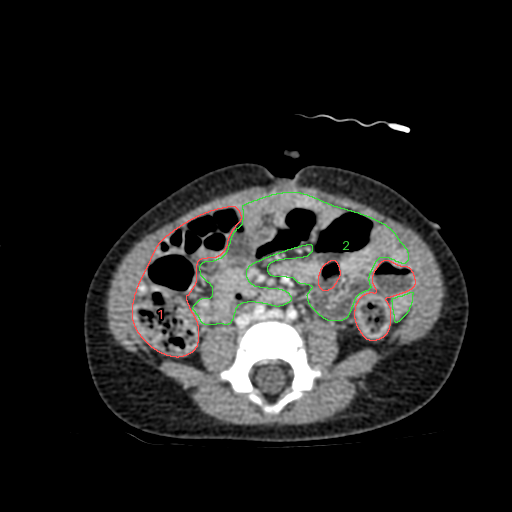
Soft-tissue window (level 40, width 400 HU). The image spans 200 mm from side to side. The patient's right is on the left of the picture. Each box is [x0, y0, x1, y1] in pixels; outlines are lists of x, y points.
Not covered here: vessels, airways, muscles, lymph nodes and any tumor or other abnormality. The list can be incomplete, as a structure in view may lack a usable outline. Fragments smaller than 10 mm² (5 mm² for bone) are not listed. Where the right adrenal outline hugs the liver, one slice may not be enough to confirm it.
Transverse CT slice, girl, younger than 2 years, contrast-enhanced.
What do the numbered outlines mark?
1: large bowel
2: small bowel
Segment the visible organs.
Large bowel at outline 227,206 235,206 241,219 220,255 197,262 196,282 186,296 198,325 197,346 192,352 178,357 161,353 140,336 132,320 132,303 138,283 156,246 166,235 200,214; [318, 260, 340, 290]; outline 383,260 389,260 398,265 409,267 413,272 415,284 411,289 385,299 390,307 389,329 383,337 369,340 358,329 354,318 354,310 358,299 362,295 376,291 372,283 372,275 378,264; area 17.7 cm². Small bowel: outline 282,192 307,194 385,224 407,249 408,260 401,263 380,257 369,274 371,287 355,298 348,316 342,320 327,320 308,303 306,295 312,287 310,285 299,283 292,277 268,273 270,262 306,256 312,246 307,244 288,249 253,263 246,270 246,276 255,286 285,290 291,296 289,302 279,306 243,302 235,309 230,323 202,323 192,307 199,299 209,298 212,287 200,275 200,264 220,258 226,252 233,232 242,223 242,205; [391, 292, 413, 322]; area 25.6 cm². Bone at outline 268,321 275,321 292,329 302,342 301,347 305,352 308,366 320,373 313,378 308,390 302,390 299,397 287,402 277,412 264,410 252,401 246,392 236,391 231,382 221,376 222,372 234,364 240,341 249,334 252,326 with a hole 267,358 281,358 289,362 294,371 293,391 272,407 267,406 256,394 247,376 254,362. The body surface (skin) is at outline 243,162 260,164 282,176 289,176 310,164 336,166 364,174 399,192 439,228 463,272 469,316 461,350 449,378 418,411 364,433 299,443 270,443 180,440 159,436 128,425 104,404 90,376 83,338 84,302 96,268 118,237 158,201 202,174.